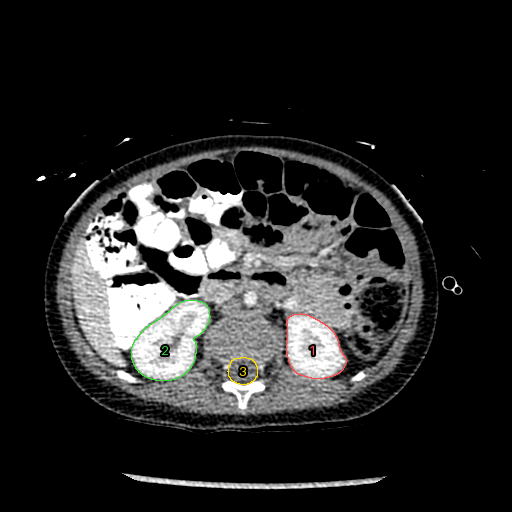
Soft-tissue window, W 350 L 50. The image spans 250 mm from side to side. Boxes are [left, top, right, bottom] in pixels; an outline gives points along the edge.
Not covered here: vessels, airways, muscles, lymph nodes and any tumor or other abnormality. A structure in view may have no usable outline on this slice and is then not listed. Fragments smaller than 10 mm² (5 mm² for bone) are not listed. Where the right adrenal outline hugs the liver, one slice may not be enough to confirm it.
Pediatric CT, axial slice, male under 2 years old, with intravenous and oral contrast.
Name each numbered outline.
1: left kidney
2: right kidney
3: vertebral canal
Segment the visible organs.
- Vertebral canal: [227, 357, 257, 384]
- Liver: outline 80,238 83,241 89,265 100,283 106,305 109,332 117,351 126,362 123,367 112,365 94,350 84,335 76,315 72,296 71,266
- Duodenum: [201, 265, 289, 302]
- Small bowel: outline 243,149 309,162 341,174 368,190 391,217 408,261 410,281 384,273 366,275 354,294 342,335 310,314 284,314 279,305 290,295 290,276 281,265 257,251 247,251 232,263 208,270 201,280 198,297 182,298 174,293 145,264 137,247 138,233 122,218 128,189 192,161
- Large bowel: outline 120,190 126,191 120,216 137,235 139,257 177,297 172,305 136,334 125,351 118,348 112,336 104,286 90,261 83,237 97,209; outline 371,274 390,276 406,282 409,286 408,305 401,325 380,350 374,362 359,358 346,341 346,329 354,299 363,281
- Right kidney: outline 184,300 205,303 210,316 205,329 193,339 196,353 191,367 180,377 171,380 155,380 142,375 131,359 134,340 145,327
- Left kidney: outline 300,313 319,320 334,332 339,347 346,358 346,363 339,373 324,378 311,378 296,373 290,366 286,353 286,321 289,316
- Bone: [117, 371, 134, 381]; outline 227,381 232,381 236,384 243,386 258,381 263,384 264,388 261,391 255,391 251,393 247,399 245,407 241,408 238,406 239,400 237,396 233,392 226,391 223,388 222,385; [354, 374, 362, 379]
- Body surface (skin): outline 219,134 286,135 339,149 362,161 391,183 419,216 431,245 439,279 435,328 415,373 393,398 377,410 356,419 332,423 250,431 194,432 131,421 112,413 90,399 62,365 46,323 44,279 52,243 72,203 93,182 135,158 171,144